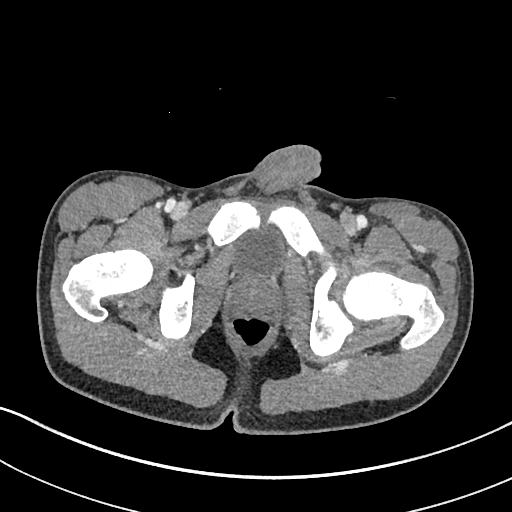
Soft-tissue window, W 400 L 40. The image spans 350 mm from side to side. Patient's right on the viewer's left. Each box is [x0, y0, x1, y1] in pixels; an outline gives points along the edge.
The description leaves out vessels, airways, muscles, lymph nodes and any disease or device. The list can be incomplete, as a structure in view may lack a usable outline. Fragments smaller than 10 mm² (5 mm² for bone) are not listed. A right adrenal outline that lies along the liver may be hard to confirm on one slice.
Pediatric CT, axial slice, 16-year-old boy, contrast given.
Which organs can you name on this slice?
Upper right femur, prostate gland, rectum, bladder and upper left femur.
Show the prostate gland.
At [225, 279, 280, 312]; area 7.4 cm².
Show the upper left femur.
Outline 369,271 387,272 430,290 444,314 444,319 427,341 411,349 401,346 401,340 414,322 409,315 393,315 367,321 358,319 346,309 343,299 345,285 354,276; area 21.2 cm².
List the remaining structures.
Upper right femur: outline 120,249 133,249 143,253 153,267 152,276 139,289 100,297 99,304 107,310 107,315 101,321 90,321 72,308 64,296 62,284 74,264 94,254; area 19.3 cm²
Rectum: [229, 314, 273, 351]; area 6.2 cm²
Bladder: [234, 226, 285, 278]; area 10.6 cm²
Remaining bones: [160, 275, 194, 338]; [208, 202, 259, 245]; outline 282,207 295,208 306,217 319,240 322,251 319,252 310,250 306,254 302,255 292,247 280,227 270,219 272,212; outline 330,267 334,269 335,276 328,290 327,297 336,303 350,321 352,329 336,351 329,355 318,355 310,346 310,326 314,307 314,291 316,284
Body surface (skin): outline 295,145 305,145 317,152 320,159 317,180 325,189 346,198 399,198 426,204 446,215 463,236 473,270 471,321 455,365 432,396 411,411 365,427 293,437 256,437 227,423 207,431 191,431 142,419 80,395 52,375 40,343 36,277 46,220 65,189 87,174 105,170 138,172 179,186 197,188 246,172 270,153